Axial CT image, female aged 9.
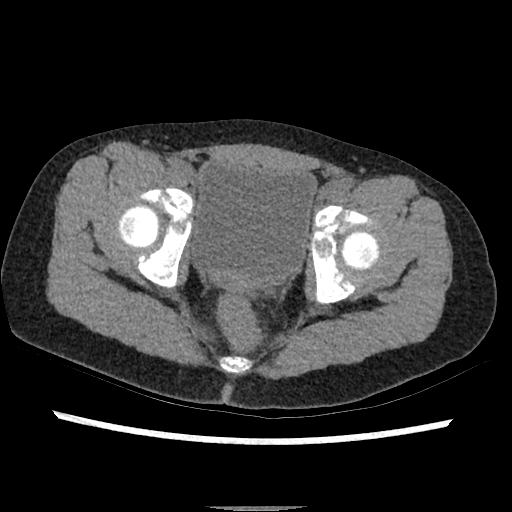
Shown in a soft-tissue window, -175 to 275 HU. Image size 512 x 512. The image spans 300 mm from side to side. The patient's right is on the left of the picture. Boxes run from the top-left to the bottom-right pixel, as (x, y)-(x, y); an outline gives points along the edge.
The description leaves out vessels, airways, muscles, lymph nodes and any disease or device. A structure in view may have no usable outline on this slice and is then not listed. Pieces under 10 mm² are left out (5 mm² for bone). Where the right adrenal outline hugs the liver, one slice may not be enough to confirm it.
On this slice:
Urinary bladder: outline (208, 161) (263, 170) (305, 170) (313, 175) (316, 187) (305, 248) (295, 271) (282, 278) (265, 279) (239, 271) (201, 269) (194, 264) (192, 246) (198, 212) (199, 172) (202, 164)
Rectum: (217, 293)-(262, 351)
Uterus and cervix: (209, 273)-(264, 291)
Right femoral head: (119, 206)-(157, 245)
Left femoral head: (342, 232)-(378, 268)
Other bones: outline (167, 188) (181, 190) (192, 200) (192, 206) (188, 214) (191, 218) (191, 227) (178, 262) (176, 281) (172, 286) (160, 285) (152, 281) (138, 267) (140, 262) (138, 259) (141, 256) (148, 259) (151, 254) (162, 246) (173, 217) (165, 209) (163, 203) (141, 196) (150, 190); (220, 358)-(248, 371); outline (328, 206) (341, 207) (341, 210) (333, 221) (337, 224) (336, 230) (338, 232) (333, 259) (337, 272) (342, 274) (354, 289) (346, 297) (326, 303) (319, 301) (316, 295) (316, 273) (312, 255) (312, 243) (314, 234) (326, 227) (325, 225) (316, 225) (316, 214); (344, 210)-(367, 224)
Skin surface: outline (226, 119) (290, 124) (376, 150) (407, 162) (452, 191) (470, 212) (481, 232) (495, 280) (493, 319) (475, 348) (431, 373) (356, 403) (323, 409) (279, 411) (237, 409) (163, 397) (42, 351) (20, 339) (12, 328) (1, 297) (1, 255) (26, 194) (46, 163) (70, 143) (108, 130) (140, 124)